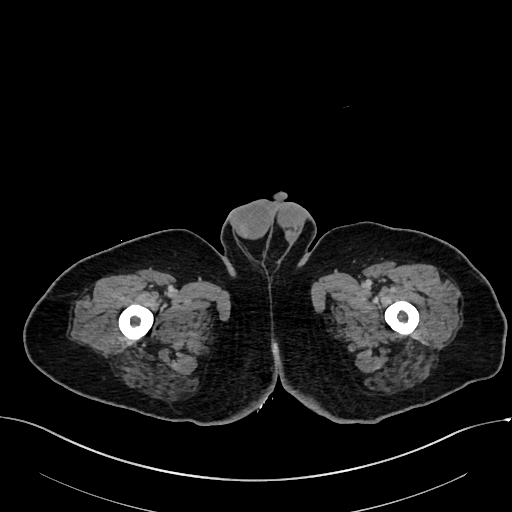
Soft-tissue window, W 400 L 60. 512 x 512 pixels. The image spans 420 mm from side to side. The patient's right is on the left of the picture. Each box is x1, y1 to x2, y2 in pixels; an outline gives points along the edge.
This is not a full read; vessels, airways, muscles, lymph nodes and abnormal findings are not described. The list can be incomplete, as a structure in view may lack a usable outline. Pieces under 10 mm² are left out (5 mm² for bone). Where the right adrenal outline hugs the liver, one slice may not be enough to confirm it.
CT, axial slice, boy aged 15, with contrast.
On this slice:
| Structure | Location |
|---|---|
| Gonads (testes) | outline [257, 200, 269, 201, 272, 205, 272, 215, 265, 233, 261, 237, 250, 239, 241, 236, 235, 230, 232, 225, 231, 219, 232, 214, 235, 210]; outline [283, 206, 293, 206, 300, 211, 299, 219, 289, 227, 282, 227, 278, 223, 278, 213]; about 11.2 cm² on this slice |
| Skeleton | outline [133, 304, 140, 305, 148, 309, 153, 316, 153, 322, 150, 328, 142, 336, 136, 339, 129, 339, 121, 331, 118, 325, 118, 320, 122, 312]; outline [398, 301, 404, 301, 409, 303, 417, 310, 419, 315, 417, 325, 410, 333, 407, 334, 400, 333, 393, 329, 384, 318, 384, 313, 386, 309] |
| Outer skin contour | outline [278, 194, 306, 210, 320, 232, 358, 222, 374, 222, 423, 232, 454, 246, 485, 277, 507, 321, 505, 351, 496, 373, 432, 403, 374, 423, 333, 421, 277, 387, 257, 409, 240, 419, 220, 425, 199, 425, 159, 419, 79, 395, 47, 377, 29, 359, 24, 347, 24, 326, 31, 310, 50, 285, 79, 260, 123, 242, 175, 228, 192, 232, 214, 245, 220, 240, 222, 227, 233, 210] |